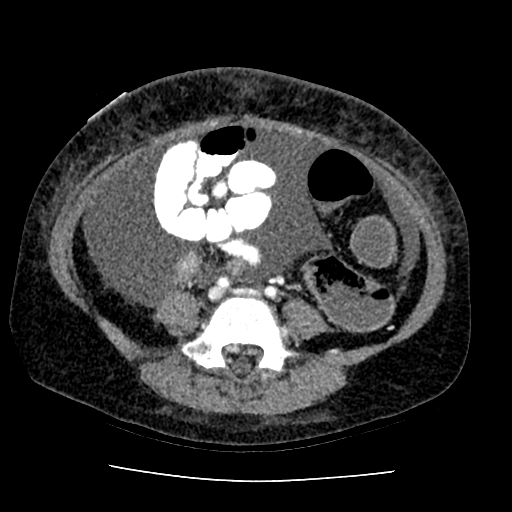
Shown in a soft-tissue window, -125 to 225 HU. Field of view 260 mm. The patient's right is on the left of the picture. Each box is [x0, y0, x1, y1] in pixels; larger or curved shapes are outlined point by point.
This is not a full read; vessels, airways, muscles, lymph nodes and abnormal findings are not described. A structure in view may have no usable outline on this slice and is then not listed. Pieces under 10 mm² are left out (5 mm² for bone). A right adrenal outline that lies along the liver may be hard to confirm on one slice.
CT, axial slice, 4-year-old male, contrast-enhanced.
On this slice:
Small intestine at outline 227,124 254,125 257,139 218,176 225,179 231,165 241,160 263,162 276,176 269,190 271,209 267,218 257,227 241,233 260,251 257,267 230,256 212,242 191,241 169,233 158,221 154,208 156,173 164,152 179,142 196,140 206,131; 30.2 cm². The large intestine is at [176, 249, 203, 285]; outline 325,251 332,252 358,272 389,287 395,296 396,306 384,326 374,331 346,331 335,325 323,312 304,283 301,264 308,257; outline 331,146 343,148 358,156 370,169 376,186 370,195 349,201 331,215 324,217 310,200 305,186 305,174 314,156; [350, 214, 396, 268]; 29.0 cm². Bones: outline 232,298 253,298 268,308 279,330 281,345 289,353 283,358 278,370 259,366 263,349 254,343 238,342 224,345 221,348 224,360 222,367 207,368 184,352 183,348 187,344 202,335 216,310. Skin surface: outline 211,67 267,70 355,96 397,121 439,164 459,200 467,228 471,326 463,365 454,381 437,397 400,415 332,435 277,445 232,446 176,439 124,423 62,397 33,378 14,338 10,302 26,215 44,173 73,135 111,100 165,76.